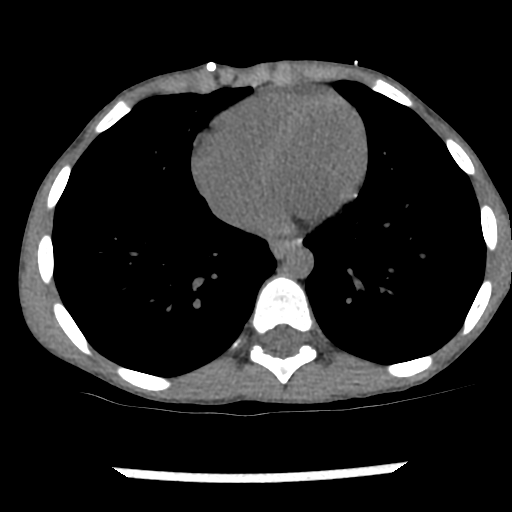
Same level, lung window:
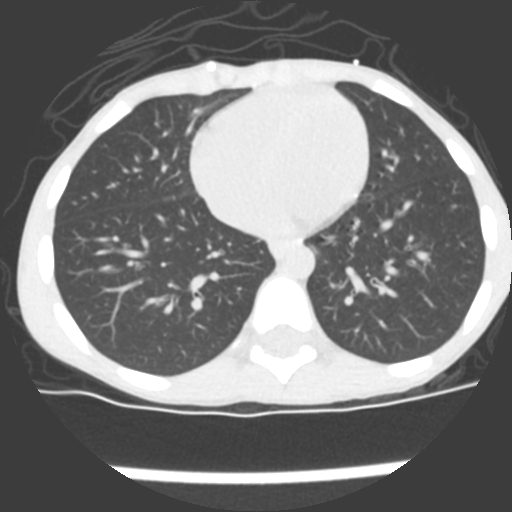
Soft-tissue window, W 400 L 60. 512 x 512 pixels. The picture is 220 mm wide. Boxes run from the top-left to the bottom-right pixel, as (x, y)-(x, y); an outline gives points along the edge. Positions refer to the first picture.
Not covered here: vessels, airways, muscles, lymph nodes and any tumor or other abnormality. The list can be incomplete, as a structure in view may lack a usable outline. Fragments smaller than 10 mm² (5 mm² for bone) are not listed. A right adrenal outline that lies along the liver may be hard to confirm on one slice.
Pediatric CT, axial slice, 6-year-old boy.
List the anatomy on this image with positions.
[{"structure": "spinal canal", "location": ["(264, 325)-(300, 358)"]},
{"structure": "right lung", "location": ["outline (246, 87) (250, 88) (249, 93) (220, 109) (196, 133) (191, 142) (189, 171) (197, 193) (211, 213) (218, 220) (264, 240) (275, 259) (275, 268) (259, 286) (253, 308) (239, 334) (210, 361) (169, 377) (125, 367) (90, 344) (58, 292) (52, 244) (56, 205) (74, 165) (86, 149) (139, 102) (153, 96) (211, 94) (221, 88) with a hole (199, 275) (206, 279) (193, 292) (191, 281)"], "area": "about 76.3 cm² on this slice"},
{"structure": "left lung", "location": ["outline (342, 80) (358, 82) (412, 110) (441, 139) (454, 162) (467, 175) (479, 207) (485, 268) (463, 322) (439, 348) (406, 361) (377, 363) (333, 343) (316, 320) (306, 292) (306, 279) (314, 269) (314, 253) (304, 244) (304, 239) (326, 222) (336, 219) (356, 199) (368, 170) (366, 126) (356, 107) (335, 89) (335, 83) with a hole (348, 267) (362, 281) (366, 289) (364, 292) (355, 291) (345, 271)"], "area": "about 60.1 cm² on this slice"},
{"structure": "heart", "location": ["outline (292, 84) (326, 86) (354, 108) (365, 134) (365, 167) (361, 184) (352, 198) (305, 233) (269, 238) (215, 214) (196, 186) (192, 157) (197, 137) (215, 118) (260, 88)"], "area": "about 38.2 cm² on this slice"},
{"structure": "esophagus", "location": ["(272, 239)-(291, 258)"]},
{"structure": "skeleton", "location": ["(37, 236)-(53, 282)", "(47, 166)-(69, 207)", "outline (56, 304) (60, 304) (69, 314) (85, 339) (89, 353) (82, 351) (62, 329) (54, 313) (54, 306)", "(96, 101)-(129, 131)", "outline (120, 368) (155, 376) (165, 380) (169, 384) (167, 387) (160, 390) (145, 389) (125, 380) (118, 373) (118, 370)", "outline (305, 345) (309, 346) (315, 351) (315, 357) (310, 361) (299, 366) (284, 383) (282, 383) (273, 372) (261, 364) (255, 362) (250, 357) (250, 353) (254, 346) (259, 346) (264, 354) (267, 354) (272, 357) (285, 359) (297, 354) (300, 348)", "(253, 277)-(311, 332)", "(373, 80)-(411, 105)", "(389, 357)-(431, 376)", "(447, 140)-(474, 173)", "outline (485, 282) (489, 282) (491, 285) (488, 303) (475, 325) (468, 332) (464, 333) (466, 317) (480, 288)", "(481, 206)-(497, 249)"]},
{"structure": "outer skin contour", "location": ["outline (278, 60) (319, 60) (383, 76) (400, 86) (465, 143) (510, 210) (510, 295) (457, 355) (426, 381) (395, 393) (335, 403) (164, 403) (125, 391) (51, 353) (30, 330) (18, 289) (18, 268) (26, 224) (38, 191) (50, 171) (113, 100) (139, 84) (199, 66) (213, 70) (219, 64) (245, 67)"]}]